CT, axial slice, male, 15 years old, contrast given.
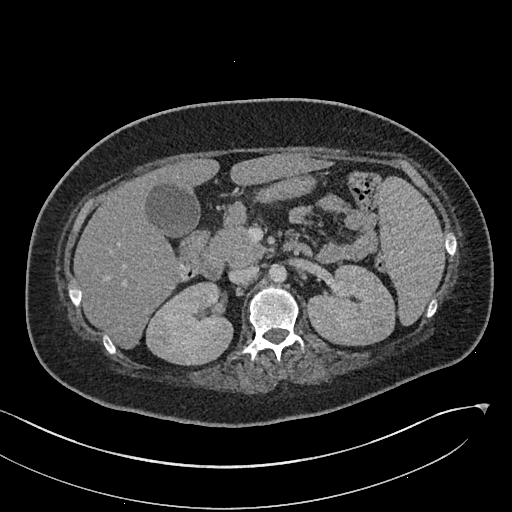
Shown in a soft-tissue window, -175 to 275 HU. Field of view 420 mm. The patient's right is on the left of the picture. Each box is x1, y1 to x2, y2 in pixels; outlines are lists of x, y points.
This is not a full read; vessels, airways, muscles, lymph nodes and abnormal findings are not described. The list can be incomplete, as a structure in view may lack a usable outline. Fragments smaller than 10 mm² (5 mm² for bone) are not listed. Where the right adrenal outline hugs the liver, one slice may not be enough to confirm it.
On this slice:
- Liver: outline [206, 158, 216, 160, 218, 170, 193, 190, 175, 181, 156, 181, 144, 195, 141, 212, 150, 227, 171, 247, 177, 280, 171, 292, 149, 316, 137, 344, 132, 348, 122, 347, 106, 332, 96, 328, 84, 312, 82, 292, 74, 274, 74, 257, 80, 238, 98, 207, 120, 185, 170, 164]; outline [279, 153, 298, 154, 316, 160, 333, 162, 319, 169, 254, 184, 238, 185, 231, 179, 229, 172, 231, 167, 236, 163]
- Gallbladder: x1=143 y1=182 x2=200 y2=236
- Right kidney: outline [199, 282, 212, 282, 219, 288, 218, 301, 197, 315, 220, 315, 229, 320, 233, 334, 227, 347, 215, 359, 197, 365, 174, 363, 154, 354, 146, 344, 146, 329, 150, 320, 176, 294]
- Large intestine: outline [205, 224, 211, 230, 212, 235, 199, 256, 198, 263, 200, 272, 198, 275, 187, 281, 179, 282, 175, 249, 181, 240, 194, 230]; x1=347 y1=170 x2=382 y2=210; x1=375 y1=250 x2=386 y2=273
- Duodenum: x1=200 y1=248 x2=224 y2=280
- Pancreas: outline [237, 200, 246, 207, 246, 221, 243, 226, 247, 229, 250, 239, 255, 243, 261, 244, 265, 251, 259, 261, 245, 267, 232, 268, 210, 249, 208, 242, 224, 226, 224, 214, 230, 205]
- Stomach: x1=252 y1=174 x2=317 y2=202
- Spinal canal: x1=264 y1=328 x2=288 y2=344
- Small intestine: outline [327, 191, 360, 210, 376, 214, 377, 223, 374, 229, 379, 245, 374, 253, 356, 262, 337, 260, 324, 264, 305, 256, 297, 249, 283, 250, 281, 248, 285, 242, 298, 240, 306, 243, 316, 253, 326, 242, 348, 245, 357, 238, 358, 232, 355, 229, 344, 226, 343, 220, 346, 215, 340, 211, 324, 211, 314, 206, 309, 216, 313, 222, 311, 224, 289, 221, 288, 210, 291, 207, 310, 204, 323, 197]
- Left kidney: outline [346, 264, 361, 266, 372, 272, 393, 299, 393, 330, 379, 341, 365, 345, 334, 343, 322, 336, 310, 321, 307, 312, 310, 298, 316, 295, 337, 296, 339, 291, 335, 273, 340, 266]
- Spleen: outline [389, 175, 407, 182, 429, 203, 439, 222, 444, 246, 444, 266, 437, 288, 417, 319, 406, 326, 398, 316, 398, 295, 385, 266, 381, 247, 378, 202, 384, 180]
- Bones: x1=70 y1=288 x2=81 y2=304; x1=102 y1=336 x2=115 y2=352; outline [269, 288, 280, 289, 286, 292, 295, 302, 297, 314, 293, 324, 293, 333, 301, 339, 303, 344, 296, 339, 293, 343, 284, 346, 279, 359, 271, 348, 258, 349, 252, 359, 252, 355, 244, 351, 256, 335, 256, 329, 250, 320, 250, 304, 257, 294] with a hole [271, 327, 282, 327, 290, 333, 282, 342, 276, 345, 262, 337, 262, 334]; x1=428 y1=302 x2=436 y2=316; x1=445 y1=234 x2=455 y2=254
- Skin surface: outline [254, 98, 310, 98, 362, 108, 413, 131, 450, 161, 479, 205, 491, 244, 493, 295, 489, 318, 479, 341, 459, 361, 368, 399, 321, 415, 266, 425, 208, 427, 181, 423, 113, 409, 69, 389, 39, 361, 26, 323, 28, 250, 36, 219, 47, 197, 88, 149, 131, 122, 191, 104]